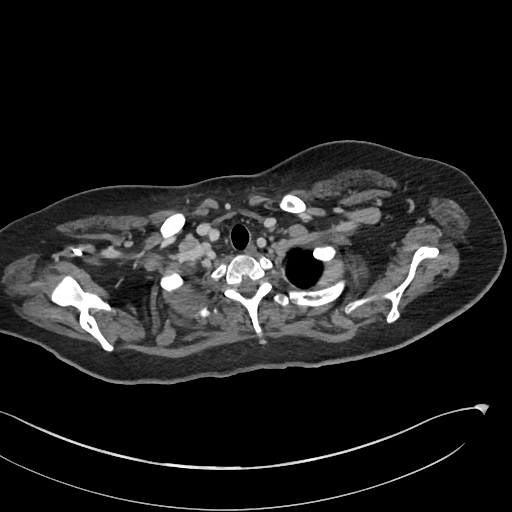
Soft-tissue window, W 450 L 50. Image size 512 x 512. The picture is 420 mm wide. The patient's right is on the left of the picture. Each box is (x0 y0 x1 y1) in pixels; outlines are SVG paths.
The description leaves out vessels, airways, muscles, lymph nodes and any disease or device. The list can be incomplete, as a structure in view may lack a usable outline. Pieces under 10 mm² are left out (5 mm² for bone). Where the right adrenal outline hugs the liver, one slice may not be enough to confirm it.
Axial CT image, 15 y, male, contrast given.
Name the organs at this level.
Spinal canal, left lung and esophagus.
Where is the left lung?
At (286 250 321 287).
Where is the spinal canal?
At (238 279 256 294).
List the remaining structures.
- Esophagus: (246 244 256 253)
- Bones: outline M67 276L72 278L84 292L94 294L109 306L110 308L108 310L89 307L87 309V313L95 320L100 333L112 347L110 350L105 349L94 336L80 325L79 318L81 312L78 308L73 305H60L52 299L54 290Z; (161 214 184 238); (161 273 182 290); (201 309 207 315); outline M244 255H248L258 263L261 258H265L270 261L271 266L263 268L262 269L264 274L257 279H252L247 273H243L241 275V280L238 283H228L226 280L225 272L217 278L212 277L213 272L222 264L225 266V271L227 272L228 266L231 262L236 257Z; outline M265 282L270 284L271 288L260 299L257 305V321L260 329V331L258 332L254 328L252 319L247 308L240 301L228 297L224 292L227 289H232L247 300L251 299L256 294L260 286Z; (275 294 287 305); (280 195 305 213); outline M340 282L343 284L340 293L334 299L320 305H302L297 302L296 298L290 297L291 292H317L334 286Z; (313 247 334 260); outline M360 300L365 301L349 311L347 310L351 307V304Z; outline M423 246L429 248H436L438 250V253L434 257H425L417 264L414 276L404 288L399 297L397 303V311L399 315L392 321H388L387 317L393 305L392 301L385 295L395 290L405 281L409 274L410 265L414 254L419 248Z
- Skin surface: outline M340 140L371 142L457 168L471 179L499 220L507 252L497 278L473 305L428 334L397 349L342 363L255 369L177 383L125 384L89 375L35 343L0 332L1 227L87 190L126 184L180 186L220 176L254 174L313 146Z